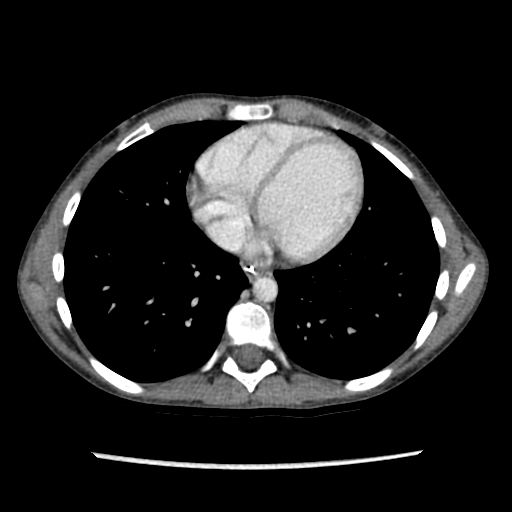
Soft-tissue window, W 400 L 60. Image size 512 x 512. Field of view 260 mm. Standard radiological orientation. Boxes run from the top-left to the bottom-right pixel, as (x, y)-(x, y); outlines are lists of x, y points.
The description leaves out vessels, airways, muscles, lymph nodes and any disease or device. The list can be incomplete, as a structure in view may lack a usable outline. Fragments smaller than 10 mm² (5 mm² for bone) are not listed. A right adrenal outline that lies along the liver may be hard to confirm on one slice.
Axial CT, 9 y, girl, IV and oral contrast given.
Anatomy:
Spinal canal: (236, 344)-(262, 368). The right lung is at outline (197, 121) (239, 123) (208, 145) (196, 158) (185, 181) (185, 200) (195, 225) (211, 242) (237, 259) (247, 285) (227, 311) (221, 337) (204, 363) (169, 379) (135, 381) (99, 360) (74, 325) (64, 291) (64, 248) (68, 230) (86, 188) (113, 156) (162, 128). The left lung is at outline (340, 131) (368, 143) (411, 182) (429, 215) (440, 260) (433, 296) (414, 340) (381, 369) (352, 379) (329, 378) (304, 369) (288, 357) (274, 329) (274, 307) (278, 295) (274, 272) (309, 264) (322, 257) (341, 241) (361, 209) (364, 195) (362, 165) (356, 151) (339, 135). The heart is at outline (257, 122) (283, 122) (331, 132) (352, 148) (359, 161) (363, 180) (361, 207) (341, 239) (311, 262) (276, 266) (233, 254) (204, 233) (188, 207) (187, 181) (199, 156) (237, 128). Esophagus: (243, 262)-(260, 278). Skeleton: (52, 254)-(63, 281); (57, 298)-(71, 327); (63, 193)-(79, 224); outline (91, 360) (97, 361) (116, 374) (136, 384) (141, 390) (139, 392) (133, 393) (120, 389) (100, 375) (92, 365); outline (146, 123) (152, 130) (150, 133) (135, 140) (125, 147) (118, 149) (119, 145) (125, 138); outline (228, 358) (231, 358) (237, 366) (238, 370) (243, 373) (251, 374) (256, 372) (267, 360) (271, 361) (276, 368) (274, 371) (266, 374) (260, 379) (255, 384) (253, 389) (249, 391) (242, 382) (233, 375) (224, 371) (224, 363); (227, 302)-(273, 348); (230, 105)-(271, 119); outline (387, 369) (390, 370) (388, 376) (373, 387) (364, 390) (350, 390) (346, 387) (353, 380) (371, 376); outline (374, 142) (394, 155) (406, 166) (411, 172) (412, 176) (409, 177) (400, 170) (373, 145); (416, 312)-(436, 347); (432, 218)-(445, 246); (436, 271)-(448, 298); (456, 264)-(474, 293). Outer skin contour at outline (190, 93) (321, 98) (361, 114) (404, 144) (427, 169) (472, 230) (487, 259) (485, 291) (471, 319) (456, 338) (433, 360) (394, 388) (362, 401) (317, 409) (196, 409) (141, 403) (95, 387) (59, 359) (33, 328) (18, 294) (18, 269) (30, 234) (61, 183) (97, 141) (149, 106).